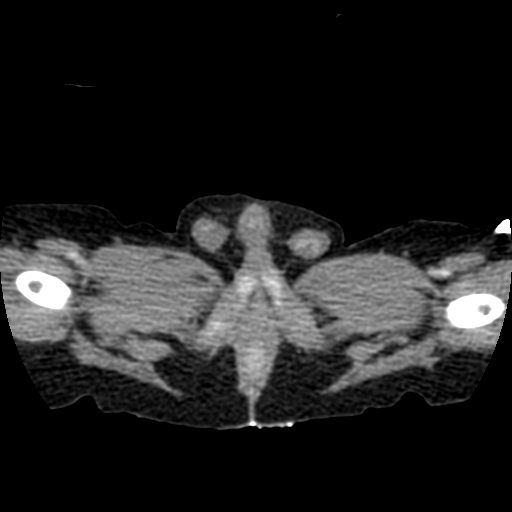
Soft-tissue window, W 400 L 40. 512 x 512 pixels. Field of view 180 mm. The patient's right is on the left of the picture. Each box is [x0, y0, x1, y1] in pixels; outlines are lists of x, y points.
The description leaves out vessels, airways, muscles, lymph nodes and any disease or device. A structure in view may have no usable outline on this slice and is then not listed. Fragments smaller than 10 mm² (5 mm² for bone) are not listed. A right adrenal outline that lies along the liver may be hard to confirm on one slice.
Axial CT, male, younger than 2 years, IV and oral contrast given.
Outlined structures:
Gonads: [191, 217, 226, 250]; [288, 228, 329, 258]
Bone: [16, 271, 70, 309]; [447, 293, 504, 328]
Body surface (skin): outline 235,193 309,208 338,223 348,242 356,242 415,219 460,222 507,235 511,243 511,267 505,311 489,359 468,397 457,403 431,405 419,395 408,393 391,406 367,409 357,415 311,419 281,427 248,425 238,429 188,427 129,413 105,412 88,397 65,407 50,406 26,368 8,316 0,271 0,241 6,209 12,204 23,203 94,204 109,210 127,224 146,222 162,230 171,230 181,210 192,200 210,194